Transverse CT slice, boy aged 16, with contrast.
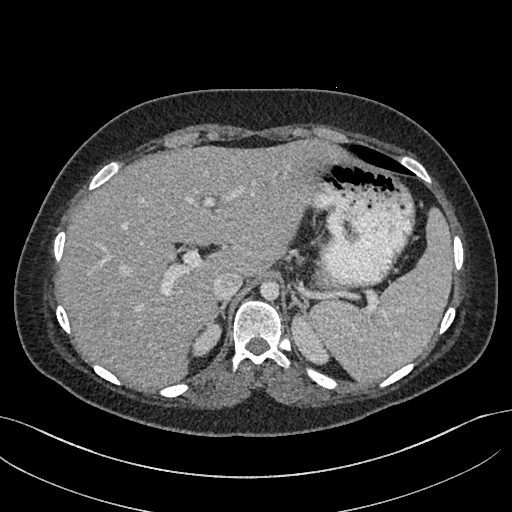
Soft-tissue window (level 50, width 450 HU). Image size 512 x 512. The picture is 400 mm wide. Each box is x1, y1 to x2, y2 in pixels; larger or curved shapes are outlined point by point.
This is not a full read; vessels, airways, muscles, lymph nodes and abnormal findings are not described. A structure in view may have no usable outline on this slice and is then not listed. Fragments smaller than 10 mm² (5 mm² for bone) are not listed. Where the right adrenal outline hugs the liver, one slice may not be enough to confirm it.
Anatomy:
- Liver: outline [308, 138, 335, 144, 357, 161, 332, 160, 322, 166, 313, 181, 307, 207, 287, 251, 260, 273, 245, 277, 233, 295, 216, 303, 217, 309, 189, 346, 185, 375, 167, 387, 152, 389, 128, 383, 94, 361, 72, 327, 61, 292, 64, 250, 70, 225, 80, 206, 110, 179, 148, 154, 198, 146, 262, 149]; about 255.4 cm² on this slice
- Right kidney: x1=191 y1=324 x2=221 y2=357; about 4.0 cm² on this slice
- Right adrenal gland: outline [227, 298, 229, 299, 223, 309, 224, 317, 223, 318, 221, 312, 219, 311, 216, 317, 213, 320, 211, 320, 210, 318, 221, 307, 223, 301]
- Spinal canal: x1=248 y1=338 x2=266 y2=353
- Left adrenal gland: outline [291, 290, 294, 291, 296, 297, 304, 306, 306, 313, 305, 315, 294, 305, 288, 308, 288, 305, 292, 300]; about 1.1 cm² on this slice
- Left kidney: outline [297, 313, 305, 319, 324, 345, 328, 355, 328, 360, 324, 364, 318, 365, 311, 362, 302, 354, 298, 348, 291, 332, 291, 322, 294, 315]; about 6.8 cm² on this slice
- Spleen: outline [432, 207, 442, 214, 449, 228, 452, 246, 451, 283, 441, 317, 429, 341, 416, 357, 380, 379, 360, 382, 330, 352, 308, 319, 308, 314, 324, 300, 338, 300, 355, 306, 366, 316, 373, 316, 386, 289, 413, 270, 425, 254, 427, 219]; about 66.7 cm² on this slice
- Stomach: outline [336, 161, 366, 166, 395, 176, 411, 194, 415, 208, 411, 236, 387, 275, 377, 283, 351, 290, 312, 288, 309, 285, 316, 269, 316, 259, 329, 235, 326, 213, 312, 209, 310, 194, 322, 169]; about 63.9 cm² on this slice
- Left lung: outline [354, 146, 362, 146, 370, 150, 374, 150, 394, 160, 407, 171, 401, 173, 399, 171, 393, 171, 391, 169, 387, 169, 385, 167, 381, 167, 373, 163, 370, 163, 357, 155, 352, 150, 352, 147]; about 3.8 cm² on this slice
- Skeleton: x1=54 y1=232 x2=65 y2=260; outline [59, 306, 63, 308, 67, 316, 67, 320, 69, 323, 69, 332, 66, 331, 58, 321, 56, 310]; outline [112, 163, 115, 163, 117, 165, 117, 171, 101, 184, 90, 189, 90, 184, 94, 177, 104, 167]; outline [96, 365, 102, 367, 113, 374, 119, 383, 118, 384, 111, 382, 99, 375, 94, 370, 94, 366]; x1=161 y1=384 x2=187 y2=397; outline [250, 301, 267, 304, 277, 313, 280, 319, 279, 329, 281, 333, 276, 347, 289, 362, 287, 366, 285, 364, 279, 364, 271, 357, 266, 357, 258, 364, 254, 363, 249, 357, 244, 357, 234, 368, 233, 358, 236, 353, 233, 337, 234, 321, 240, 307] with a hole [251, 337, 263, 337, 270, 345, 270, 348, 261, 355, 255, 356, 244, 347]; x1=280 y1=339 x2=289 y2=349; outline [310, 369, 330, 378, 336, 384, 332, 388, 327, 388, 320, 385, 309, 375, 308, 370]; outline [408, 364, 413, 365, 412, 368, 405, 375, 387, 385, 381, 385, 394, 372]; outline [403, 158, 410, 158, 418, 163, 424, 169, 429, 178, 429, 181, 423, 179, 402, 163]; outline [450, 308, 452, 308, 455, 312, 453, 319, 446, 329, 440, 333, 442, 320, 446, 312]; x1=453 y1=237 x2=463 y2=268
- Outer skin contour: outline [221, 88, 307, 88, 353, 94, 400, 112, 441, 145, 477, 201, 489, 231, 497, 270, 497, 308, 491, 335, 483, 352, 462, 373, 414, 399, 333, 429, 285, 437, 198, 437, 139, 425, 101, 411, 37, 369, 26, 354, 18, 334, 14, 282, 30, 229, 60, 171, 95, 132, 119, 114, 156, 98]